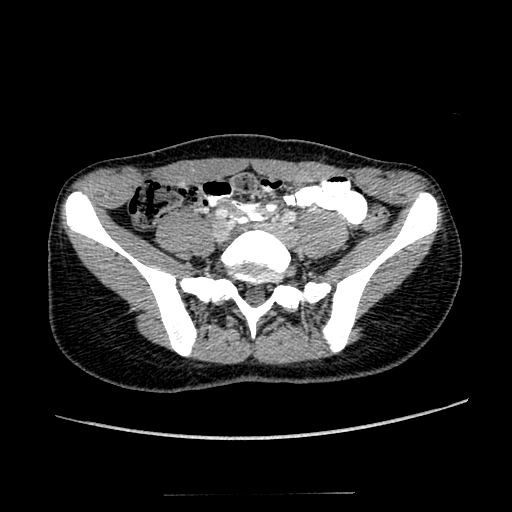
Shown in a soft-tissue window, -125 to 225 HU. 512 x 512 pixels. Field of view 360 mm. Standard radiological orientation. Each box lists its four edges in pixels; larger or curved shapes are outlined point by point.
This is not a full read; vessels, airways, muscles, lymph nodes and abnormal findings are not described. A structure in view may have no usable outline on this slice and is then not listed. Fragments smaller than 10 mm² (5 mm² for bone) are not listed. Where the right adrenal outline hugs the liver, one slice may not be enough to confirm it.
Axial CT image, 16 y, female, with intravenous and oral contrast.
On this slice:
Small intestine: outline (248, 172) (259, 178) (284, 182) (273, 198) (293, 194) (330, 176) (345, 176) (350, 180) (350, 190) (365, 202) (365, 215) (357, 223) (352, 223) (340, 211) (325, 209) (315, 203) (285, 207) (271, 219) (242, 226) (229, 209) (203, 206) (176, 209) (149, 227) (139, 227) (133, 224) (128, 213) (130, 197) (148, 176) (181, 185) (226, 179)
Large intestine: outline (370, 204) (379, 204) (386, 208) (390, 214) (386, 225) (382, 229) (374, 232) (366, 231) (362, 227) (362, 222) (369, 212)
Bones: outline (74, 192) (86, 196) (106, 233) (124, 251) (140, 263) (175, 278) (176, 289) (196, 333) (187, 355) (178, 353) (172, 347) (150, 285) (138, 269) (125, 256) (72, 230) (68, 225) (65, 204); outline (199, 277) (229, 281) (237, 290) (238, 295) (253, 308) (264, 303) (272, 295) (274, 289) (280, 285) (294, 287) (301, 292) (302, 297) (295, 308) (291, 306) (285, 307) (274, 301) (257, 319) (255, 335) (252, 337) (245, 315) (231, 296) (228, 298) (222, 296) (216, 301) (211, 298) (204, 301) (194, 293) (185, 291) (182, 288) (180, 283) (184, 278); outline (252, 230) (265, 231) (275, 236) (285, 246) (290, 259) (286, 268) (282, 272) (271, 269) (265, 263) (261, 264) (245, 259) (240, 263) (230, 266) (223, 262) (221, 257) (228, 246) (243, 233); left=237, top=274, right=256, bottom=281; outline (309, 282) (313, 282) (316, 284) (326, 283) (330, 286) (330, 289) (323, 297) (314, 302) (310, 302) (304, 295) (305, 287); outline (421, 193) (429, 194) (436, 202) (435, 229) (395, 252) (374, 270) (361, 293) (345, 345) (340, 350) (333, 351) (323, 330) (331, 317) (337, 285) (349, 275) (369, 265) (388, 247) (397, 237) (410, 209)
Skin surface: outline (219, 134) (260, 134) (316, 142) (377, 160) (410, 164) (435, 180) (459, 236) (461, 275) (447, 316) (421, 349) (402, 364) (368, 377) (325, 383) (249, 381) (174, 393) (149, 393) (112, 385) (86, 373) (63, 354) (52, 335) (48, 315) (48, 236) (54, 206) (63, 185) (78, 171) (102, 160) (141, 154)